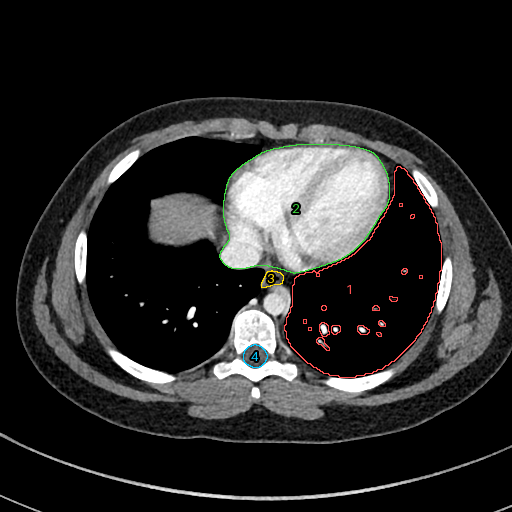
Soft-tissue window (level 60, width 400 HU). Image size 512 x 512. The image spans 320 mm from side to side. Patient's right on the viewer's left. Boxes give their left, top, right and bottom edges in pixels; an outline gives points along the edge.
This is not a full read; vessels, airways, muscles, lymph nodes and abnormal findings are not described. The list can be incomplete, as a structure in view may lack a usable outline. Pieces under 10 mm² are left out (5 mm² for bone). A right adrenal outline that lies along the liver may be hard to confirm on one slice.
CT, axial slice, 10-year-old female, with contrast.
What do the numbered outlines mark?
1: left lung
2: heart
3: esophagus
4: vertebral canal
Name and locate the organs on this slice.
Right lung at outline (192, 137) (250, 144) (259, 150) (225, 178) (217, 198) (193, 189) (177, 189) (151, 197) (143, 226) (145, 239) (152, 246) (175, 250) (208, 242) (226, 268) (258, 268) (263, 276) (259, 290) (234, 313) (221, 346) (190, 367) (169, 371) (149, 367) (129, 357) (102, 326) (88, 293) (88, 233) (108, 189) (137, 160) (155, 148) with a hole (191, 305) (196, 307) (196, 315) (187, 322) (185, 312); area 94.8 cm². Liver at outline (182, 192) (207, 198) (216, 206) (221, 222) (220, 236) (217, 240) (206, 236) (183, 245) (170, 245) (152, 240) (149, 231) (149, 215) (152, 203) (162, 196); area 12.6 cm². The heart is at outline (296, 144) (349, 145) (373, 152) (388, 177) (386, 207) (365, 239) (349, 254) (331, 263) (295, 273) (267, 265) (228, 267) (219, 254) (229, 239) (223, 217) (224, 193) (229, 177) (261, 152); area 68.9 cm². Vertebral canal at left=243, top=344, right=267, bottom=367. The esophagus is at left=261, top=270, right=283, bottom=287; area 1.2 cm². Left lung: outline (397, 166) (404, 168) (413, 179) (437, 223) (441, 270) (431, 312) (415, 340) (382, 369) (355, 377) (323, 373) (307, 363) (286, 338) (284, 325) (292, 305) (294, 278) (305, 272) (317, 272) (347, 258) (370, 238) (394, 194) with a hole (322, 322) (328, 326) (329, 333) (325, 336) (319, 330) with a hole (359, 325) (369, 331) (361, 334) (357, 330); area 72.6 cm². The bone is at left=74, top=233, right=86, bottom=281; outline (135, 151) (138, 152) (135, 160) (117, 178) (112, 181) (109, 181) (108, 179) (110, 173) (114, 167) (127, 155); outline (111, 351) (117, 352) (146, 368) (171, 376) (173, 379) (171, 381) (164, 383) (155, 383) (140, 379) (125, 370) (118, 364) (111, 355); outline (236, 359) (241, 360) (246, 365) (254, 369) (261, 367) (268, 361) (276, 361) (282, 365) (291, 364) (295, 366) (296, 374) (291, 380) (286, 379) (280, 375) (270, 374) (254, 381) (240, 373) (231, 373) (221, 379) (214, 373) (214, 368) (217, 365) (222, 363) (229, 364); left=233, top=310, right=275, bottom=353; left=251, top=388, right=259, bottom=398; outline (388, 371) (390, 371) (391, 374) (384, 381) (371, 388) (359, 392) (348, 392) (340, 390) (327, 383) (331, 378) (362, 378); outline (415, 171) (420, 173) (434, 189) (437, 197) (436, 205) (432, 205) (422, 192) (414, 177); left=437, top=259, right=452, bottom=310. The body surface (skin) is at outline (213, 96) (322, 100) (364, 106) (398, 118) (431, 139) (467, 176) (510, 236) (510, 358) (465, 400) (419, 425) (379, 437) (329, 444) (239, 443) (148, 435) (113, 425) (84, 410) (54, 388) (26, 352) (16, 318) (18, 274) (34, 227) (74, 166) (115, 127) (162, 104).